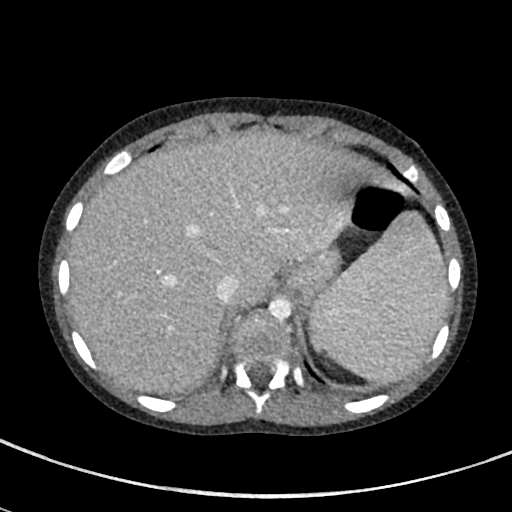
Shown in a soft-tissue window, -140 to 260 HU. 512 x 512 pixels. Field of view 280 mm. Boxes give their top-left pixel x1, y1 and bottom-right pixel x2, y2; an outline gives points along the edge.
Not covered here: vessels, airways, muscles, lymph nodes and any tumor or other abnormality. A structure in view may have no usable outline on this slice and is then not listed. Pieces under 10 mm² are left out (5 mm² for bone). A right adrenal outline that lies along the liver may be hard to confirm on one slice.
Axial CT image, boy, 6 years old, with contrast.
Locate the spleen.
Outline [407, 210, 421, 216, 437, 244, 445, 269, 446, 301, 431, 346, 418, 366, 394, 381, 373, 381, 357, 374, 321, 347, 312, 330, 311, 315, 318, 299]; about 46.0 cm² on this slice.
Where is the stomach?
Outline [332, 244, 337, 246, 341, 257, 341, 271, 338, 277, 309, 305, 297, 303, 287, 295, 283, 288, 282, 282, 285, 275, 293, 266, 306, 261]; about 6.6 cm² on this slice.
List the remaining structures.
Spinal canal: outline [253, 362, 260, 362, 265, 364, 270, 370, 269, 380, 266, 385, 262, 387, 254, 385, 250, 379, 248, 369]
Left lung: x1=388 y1=165 x2=397 y2=174
Liver: outline [257, 124, 303, 134, 362, 154, 379, 164, 412, 194, 370, 180, 356, 185, 350, 194, 345, 226, 334, 241, 290, 266, 275, 292, 266, 300, 259, 303, 237, 300, 229, 306, 221, 322, 211, 374, 194, 390, 149, 394, 119, 382, 99, 364, 78, 331, 72, 314, 71, 252, 84, 212, 95, 196, 120, 172, 165, 142]; about 154.5 cm² on this slice
Large intestine: outline [368, 184, 377, 184, 394, 189, 403, 196, 404, 200, 403, 207, 399, 213, 385, 231, 378, 235, 363, 233, 353, 227, 348, 220, 348, 211, 353, 194, 362, 186]; about 6.6 cm² on this slice
Left adrenal gland: x1=308 y1=332 x2=320 y2=352
Skeleton: x1=58 y1=260 x2=69 y2=293; x1=66 y1=203 x2=82 y2=230; outline [74, 332, 76, 332, 83, 340, 89, 350, 91, 359, 95, 367, 92, 367, 88, 364, 78, 353, 72, 337, 72, 334]; outline [122, 152, 126, 152, 130, 157, 129, 162, 114, 173, 106, 173, 106, 166, 113, 158]; outline [141, 396, 167, 400, 172, 402, 174, 406, 166, 411, 156, 411, 143, 405, 138, 400, 138, 398]; x1=236 y1=364 x2=250 y2=387; x1=249 y1=392 x2=268 y2=411; x1=269 y1=360 x2=288 y2=388; x1=294 y1=368 x2=302 y2=384; outline [380, 395, 386, 396, 387, 398, 379, 406, 368, 411, 352, 412, 345, 406, 346, 404, 351, 402, 358, 402]; x1=404 y1=166 x2=417 y2=181; x1=432 y1=326 x2=448 y2=357; x1=435 y1=206 x2=449 y2=230; x1=448 y1=259 x2=459 y2=288
Outer skin contour: outline [226, 96, 318, 100, 375, 114, 412, 138, 452, 190, 467, 221, 475, 250, 475, 308, 455, 363, 440, 384, 416, 406, 374, 425, 327, 435, 184, 435, 142, 425, 112, 410, 76, 378, 64, 361, 48, 327, 38, 284, 42, 234, 62, 188, 101, 143, 134, 118, 172, 104]